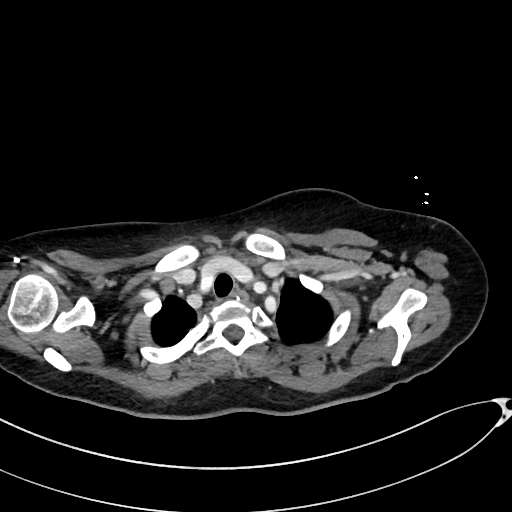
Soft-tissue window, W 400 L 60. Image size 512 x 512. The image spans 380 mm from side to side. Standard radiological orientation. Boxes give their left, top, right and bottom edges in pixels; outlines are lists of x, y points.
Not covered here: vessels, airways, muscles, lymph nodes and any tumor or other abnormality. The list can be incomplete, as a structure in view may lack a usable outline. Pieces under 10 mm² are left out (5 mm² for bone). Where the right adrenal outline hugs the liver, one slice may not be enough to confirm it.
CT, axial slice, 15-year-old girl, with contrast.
On this slice:
Spinal canal: left=222, top=324, right=243, bottom=341. Right lung at left=152, top=296, right=195, bottom=345. The left lung is at outline (290, 279) (296, 280) (304, 288) (324, 300) (331, 312) (331, 321) (327, 330) (317, 339) (289, 343) (280, 334) (276, 322) (276, 314) (280, 306) (282, 289). Esophagus: left=228, top=288, right=249, bottom=303. Skeleton: left=8, top=275, right=57, bottom=332; outline (47, 348) (55, 350) (66, 360) (71, 366) (71, 368) (68, 370) (62, 370) (51, 364) (44, 357) (44, 351); outline (82, 297) (85, 297) (93, 307) (93, 323) (91, 325) (75, 325) (63, 332) (56, 331) (53, 325) (58, 316) (62, 312) (68, 312) (72, 309) (78, 300); outline (204, 316) (209, 321) (206, 330) (193, 345) (179, 357) (172, 361) (159, 364) (152, 362) (143, 356) (141, 352) (141, 349) (143, 347) (167, 348) (176, 345) (201, 322); left=143, top=298, right=161, bottom=316; outline (184, 245) (191, 246) (197, 251) (198, 255) (193, 261) (174, 270) (163, 272) (156, 271) (156, 266) (158, 262) (165, 255); outline (227, 301) (234, 301) (238, 307) (226, 308) (218, 315) (216, 320) (217, 322) (242, 316) (246, 316) (251, 321) (254, 310) (259, 308) (270, 320) (271, 324) (261, 325) (260, 323) (263, 320) (258, 312) (256, 313) (257, 315) (255, 321) (251, 323) (267, 338) (259, 343) (248, 346) (239, 355) (236, 355) (221, 346) (208, 349) (202, 353) (197, 353) (194, 349) (212, 333) (216, 323) (211, 315) (211, 312) (215, 307) with a hole (230, 323) (235, 323) (241, 326) (244, 330) (244, 336) (235, 346) (221, 334) (221, 331); left=246, top=234, right=284, bottom=259; outline (301, 274) (320, 282) (322, 285) (321, 291) (316, 292) (303, 285) (299, 278); outline (346, 311) (349, 312) (350, 317) (349, 323) (343, 335) (334, 343) (328, 345) (330, 330) (334, 322) (340, 314); outline (410, 288) (423, 293) (426, 297) (426, 302) (422, 308) (414, 311) (408, 316) (407, 326) (410, 330) (410, 338) (401, 354) (399, 362) (393, 365) (391, 362) (397, 349) (397, 332) (391, 325) (379, 328) (378, 322) (397, 303) (401, 295). Outer skin contour at outline (305, 188) (336, 190) (372, 206) (443, 220) (457, 229) (473, 247) (487, 277) (485, 307) (472, 333) (434, 369) (374, 397) (307, 413) (271, 415) (239, 411) (199, 419) (157, 419) (58, 397) (0, 368) (1, 240) (43, 230) (92, 224) (181, 222) (205, 218).